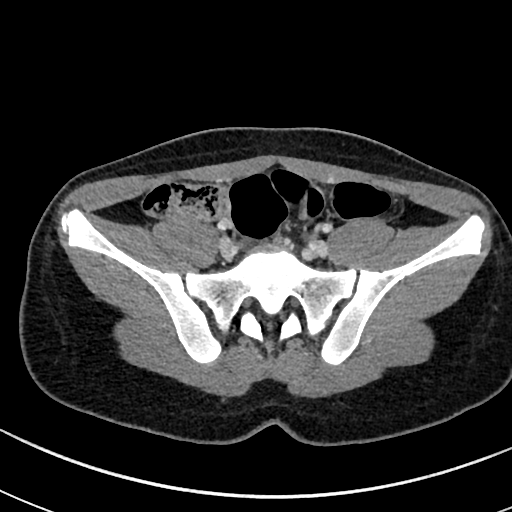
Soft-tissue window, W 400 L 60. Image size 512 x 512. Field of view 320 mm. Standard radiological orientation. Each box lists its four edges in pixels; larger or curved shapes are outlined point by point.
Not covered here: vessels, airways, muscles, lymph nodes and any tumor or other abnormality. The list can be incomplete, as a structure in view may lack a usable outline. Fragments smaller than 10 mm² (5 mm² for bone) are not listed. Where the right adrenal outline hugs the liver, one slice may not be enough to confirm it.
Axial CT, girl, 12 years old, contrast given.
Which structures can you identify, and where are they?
Large intestine: outline (278, 167) (315, 183) (325, 197) (325, 209) (315, 219) (289, 216) (267, 239) (251, 240) (239, 236) (230, 223) (229, 206) (216, 221) (155, 217) (141, 208) (145, 194) (166, 181) (218, 183) (227, 188) (235, 180); outline (338, 182) (368, 182) (384, 188) (391, 193) (391, 206) (386, 212) (380, 215) (356, 217) (341, 221) (333, 211) (328, 200) (330, 188). Bones at outline (76, 209) (111, 244) (126, 255) (149, 268) (162, 273) (176, 273) (181, 278) (184, 291) (203, 313) (211, 335) (220, 346) (217, 357) (202, 363) (187, 352) (164, 301) (156, 289) (138, 273) (104, 253) (71, 246) (68, 243) (68, 230) (63, 230) (61, 221) (64, 215); outline (280, 251) (291, 254) (314, 270) (355, 270) (351, 294) (334, 304) (324, 326) (316, 333) (310, 333) (306, 312) (291, 294) (274, 313) (267, 312) (254, 296) (248, 295) (239, 305) (239, 313) (230, 318) (227, 327) (222, 328) (206, 301) (188, 291) (188, 273) (221, 273) (234, 268) (251, 254); outline (247, 313) (251, 314) (259, 324) (262, 336) (260, 340) (246, 334) (242, 331) (240, 327) (242, 317); outline (292, 314) (297, 318) (300, 330) (292, 335) (280, 338) (282, 325); outline (474, 215) (484, 224) (478, 254) (447, 257) (405, 275) (382, 296) (367, 319) (357, 345) (341, 362) (328, 363) (322, 357) (324, 342) (342, 310) (356, 292) (361, 269) (381, 273) (405, 265) (439, 245). The skin surface is at outline (233, 126) (320, 127) (351, 132) (395, 148) (479, 190) (511, 232) (510, 384) (481, 405) (437, 427) (380, 443) (332, 447) (304, 443) (276, 427) (225, 445) (177, 441) (109, 423) (66, 407) (48, 396) (33, 380) (24, 362) (18, 314) (28, 248) (49, 203) (69, 180) (85, 170) (186, 134).